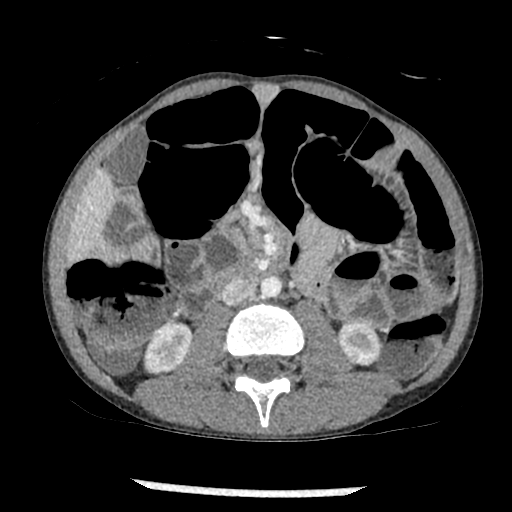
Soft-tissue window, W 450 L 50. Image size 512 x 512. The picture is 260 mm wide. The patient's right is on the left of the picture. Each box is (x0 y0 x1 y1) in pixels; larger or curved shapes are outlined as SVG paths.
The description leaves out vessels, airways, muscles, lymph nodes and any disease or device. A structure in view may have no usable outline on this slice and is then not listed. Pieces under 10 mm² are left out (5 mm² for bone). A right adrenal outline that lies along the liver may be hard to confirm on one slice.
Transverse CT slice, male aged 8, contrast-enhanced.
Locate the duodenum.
Outline M200 285L211 287L215 290L216 294L211 303L198 317L195 319H189L185 316L182 311L180 296L183 291Z; 2.3 cm².
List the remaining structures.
Large intestine: outline M88 256H98L112 264L126 258L151 264L159 268L177 290V308L151 333L137 365L124 375L109 374L93 359L68 302V268L75 260Z; outline M234 84L248 87L261 103L258 129L247 145L251 154V179L228 213L205 236L185 241L165 239L152 227L138 193L148 149L146 116L171 102Z; outline M317 136L335 139L399 200L405 214V225L393 242L383 245L368 243L329 227L316 217L298 194L293 181L294 161L299 149Z; outline M430 312L440 313L447 321L441 345L434 357L408 380L398 379L383 372L379 366V357L390 327Z; 89.5 cm²
Liver: outline M97 168H100L112 183L111 194L92 244L85 251L68 259L67 244L72 221L85 187Z; 5.8 cm²
Small intestine: outline M129 186L135 188L143 215L161 240L193 242L225 225L239 228L248 244L264 254L253 262V275L233 278L221 290L208 283L179 289L163 268L138 257L125 256L110 261L101 254L85 255L98 238L114 192Z; outline M257 83L304 90L372 112L418 156L443 200L456 239L459 281L455 297L448 305L377 327L334 317L320 302L299 290L287 266L278 258V226L259 196L261 154L258 151L253 155L250 149V144L259 134L264 113L262 100L253 87Z with a hole M316 134H330L338 139L400 198L408 221L404 234L394 245L386 248L371 246L325 227L297 196L291 179L293 156L304 140Z; 90.2 cm²
Gallbladder: outline M136 124L140 125L145 133L146 144L143 163L137 179L132 183L123 184L113 180L106 173L103 164L108 152L114 144L126 131Z; 4.6 cm²
Right kidney: outline M168 322L183 324L190 329L192 338L189 346L181 361L174 368L161 372L148 371L144 366V357L147 347L156 331Z; 4.6 cm²
Left kidney: outline M349 323H357L368 326L377 336L379 342V352L375 360L371 363L366 365L356 363L343 353L338 342V333L345 324Z; 3.6 cm²
Bones: outline M260 304L278 307L293 317L303 335V345L299 351L290 355L252 353L238 356L233 355L225 348L228 330L234 318L241 310Z; outline M240 376H246L260 383H267L274 379H280L283 377L289 381V391L280 392L274 398L271 404L267 426H262L258 410L251 397L246 392L238 391L235 388L236 379Z
Skin surface: outline M205 73L247 77L311 76L334 82L414 128L445 162L461 189L475 226L482 265V297L477 326L467 352L453 374L430 396L388 419L340 437L310 441H243L188 435L153 427L104 399L70 366L52 331L43 291V247L56 200L79 159L104 133L170 86Z